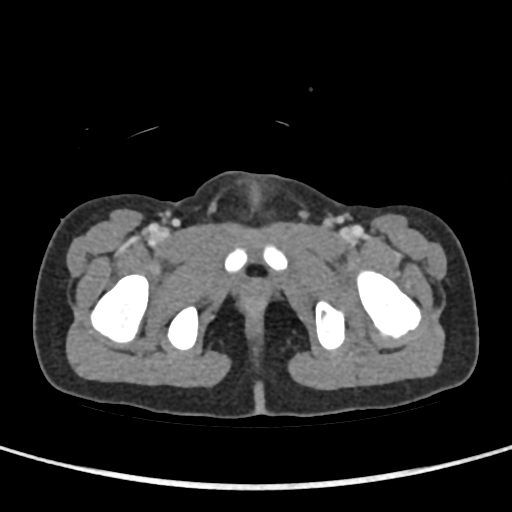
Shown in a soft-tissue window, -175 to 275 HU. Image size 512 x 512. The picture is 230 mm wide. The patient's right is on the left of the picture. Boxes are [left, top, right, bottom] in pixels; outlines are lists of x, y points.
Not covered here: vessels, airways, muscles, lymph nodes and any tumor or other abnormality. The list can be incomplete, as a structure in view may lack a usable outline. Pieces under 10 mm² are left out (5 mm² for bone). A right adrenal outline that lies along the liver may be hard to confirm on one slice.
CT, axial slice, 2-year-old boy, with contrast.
Outlined structures:
[{"structure": "rectum", "location": ["[242, 296, 264, 317]"]},
{"structure": "prostate", "location": ["[242, 279, 267, 295]"]},
{"structure": "right proximal femur", "location": ["outline 131,275 141,276 146,280 147,302 134,336 127,341 116,341 96,329 92,323 91,315 102,297 122,279"]},
{"structure": "left proximal femur", "location": ["outline 363,271 373,272 387,278 416,306 419,312 419,320 415,327 408,329 398,337 393,337 374,323 362,302 358,290 358,276"]},
{"structure": "other bones", "location": ["[168, 307, 197, 350]", "[225, 249, 246, 271]", "[264, 246, 287, 269]", "[316, 301, 344, 349]"]},
{"structure": "outer skin contour", "location": ["outline 227,172 282,176 342,202 366,206 412,206 442,220 464,252 473,283 478,351 469,375 453,388 406,405 289,418 212,419 167,415 89,401 55,387 45,376 37,358 33,338 33,304 44,253 64,217 88,201 110,195 138,194 168,200 180,198"]}]